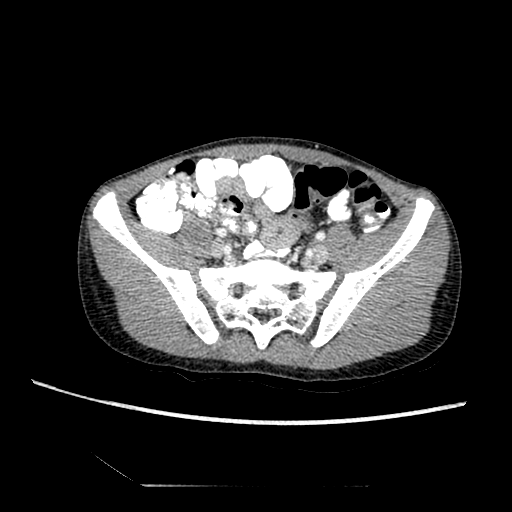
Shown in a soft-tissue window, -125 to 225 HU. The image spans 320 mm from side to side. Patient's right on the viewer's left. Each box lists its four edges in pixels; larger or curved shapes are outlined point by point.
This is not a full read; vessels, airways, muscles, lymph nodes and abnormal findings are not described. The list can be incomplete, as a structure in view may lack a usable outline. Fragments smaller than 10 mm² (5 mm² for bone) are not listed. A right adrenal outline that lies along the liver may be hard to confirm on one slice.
Pediatric CT, axial slice, 10-year-old boy.
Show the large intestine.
Outline (189, 157) (194, 158) (196, 161) (195, 170) (191, 175) (180, 180) (176, 186) (179, 196) (177, 205) (183, 213) (179, 228) (172, 233) (168, 233) (142, 223) (136, 209) (136, 199) (140, 193) (159, 174) (178, 161); outline (308, 162) (342, 166) (348, 170) (360, 169) (371, 176) (380, 186) (385, 200) (392, 208) (391, 216) (383, 227) (371, 233) (360, 228) (359, 219) (355, 214) (356, 209) (352, 204) (353, 191) (346, 186) (311, 209) (310, 214) (314, 223) (311, 231) (307, 232) (300, 228) (291, 219) (288, 211) (294, 196) (294, 174).
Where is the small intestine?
Outline (264, 154) (279, 157) (289, 168) (292, 195) (285, 215) (302, 233) (287, 257) (243, 260) (240, 254) (245, 242) (223, 223) (210, 221) (182, 206) (178, 186) (196, 174) (198, 162) (203, 157) (249, 161); outline (347, 188) (349, 188) (350, 190) (349, 207) (352, 212) (351, 216) (343, 221) (336, 221) (330, 219) (326, 212) (328, 201).
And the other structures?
Bones: outline (109, 192) (114, 193) (121, 217) (140, 247) (158, 263) (174, 269) (187, 270) (190, 273) (196, 285) (196, 296) (204, 305) (218, 332) (218, 337) (213, 343) (206, 343) (194, 331) (156, 274) (94, 217) (93, 210) (96, 204); outline (257, 259) (277, 261) (298, 272) (334, 272) (336, 276) (331, 286) (315, 301) (315, 314) (302, 333) (282, 329) (263, 348) (258, 346) (247, 328) (228, 327) (220, 319) (216, 310) (217, 301) (201, 284) (199, 276) (201, 268) (237, 267) with a hole (236, 281) (252, 288) (238, 300) (227, 293) (228, 286) with a hole (293, 281) (299, 282) (302, 285) (300, 290) (304, 292) (297, 299) (290, 300) (281, 288) with a hole (251, 307) (276, 307) (282, 313) (267, 323) (260, 323) (248, 312); outline (418, 198) (429, 200) (434, 207) (418, 242) (404, 257) (404, 260) (400, 260) (374, 282) (340, 328) (325, 343) (313, 346) (311, 342) (316, 336) (323, 311) (344, 276) (347, 273) (372, 266) (391, 249) (409, 223)
Skin surface: outline (241, 136) (297, 138) (325, 144) (422, 186) (439, 199) (457, 235) (461, 285) (453, 326) (430, 355) (404, 369) (370, 379) (296, 382) (262, 375) (191, 373) (149, 365) (116, 352) (101, 340) (86, 317) (77, 271) (80, 223) (91, 196) (105, 182) (130, 170) (202, 144)